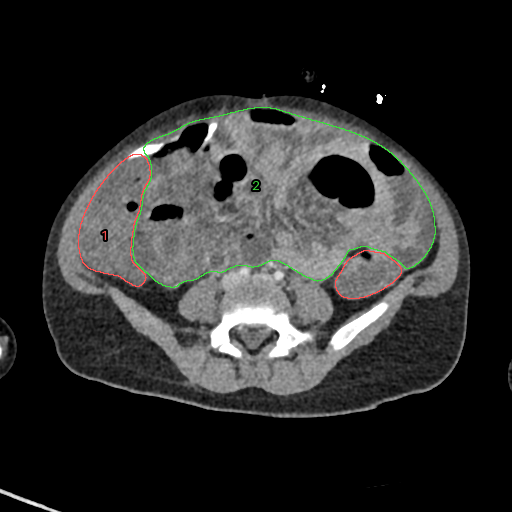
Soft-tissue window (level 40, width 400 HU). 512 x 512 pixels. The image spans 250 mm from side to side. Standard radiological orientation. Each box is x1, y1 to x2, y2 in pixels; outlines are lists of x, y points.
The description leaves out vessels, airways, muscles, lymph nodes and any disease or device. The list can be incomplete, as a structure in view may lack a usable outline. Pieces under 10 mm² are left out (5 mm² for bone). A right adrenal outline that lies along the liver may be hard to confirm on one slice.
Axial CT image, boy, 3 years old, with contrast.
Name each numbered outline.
1: large intestine
2: small intestine
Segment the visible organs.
- Small intestine: outline [254, 107, 276, 108, 343, 128, 391, 152, 417, 180, 433, 211, 435, 234, 425, 256, 414, 266, 405, 268, 384, 251, 361, 246, 350, 249, 331, 275, 317, 281, 277, 260, 253, 267, 236, 265, 222, 272, 210, 271, 174, 287, 155, 281, 135, 262, 132, 250, 143, 193, 151, 177, 150, 161, 143, 147, 150, 140, 189, 122]
- Large intestine: outline [132, 154, 144, 156, 150, 170, 133, 225, 130, 248, 132, 261, 146, 277, 139, 286, 117, 275, 88, 268, 82, 262, 78, 248, 80, 223, 92, 196, 107, 175]; x1=335 y1=250 x2=401 y2=298
- Bones: outline [260, 307, 268, 307, 276, 314, 285, 315, 289, 323, 296, 330, 307, 335, 307, 337, 291, 347, 285, 354, 273, 356, 271, 352, 279, 337, 279, 333, 274, 328, 265, 323, 237, 323, 229, 329, 228, 337, 230, 343, 239, 351, 239, 355, 222, 351, 212, 344, 212, 333, 226, 314, 239, 308]; outline [382, 303, 385, 304, 386, 307, 379, 316, 361, 329, 345, 345, 340, 348, 334, 347, 332, 344, 332, 339, 341, 328, 368, 312, 375, 306]
- Skin surface: outline [1, 322, 11, 331, 15, 341, 15, 354, 13, 360, 8, 368, 1, 373, 1, 369, 8, 362, 12, 352, 12, 343, 10, 337, 5, 329, 1, 326]; outline [210, 94, 270, 97, 286, 94, 323, 100, 395, 139, 420, 158, 441, 181, 457, 208, 467, 237, 469, 301, 461, 352, 451, 372, 440, 383, 420, 393, 356, 413, 329, 417, 264, 417, 215, 411, 125, 391, 83, 377, 64, 364, 52, 340, 42, 305, 44, 254, 60, 206, 80, 177, 131, 130, 171, 106]